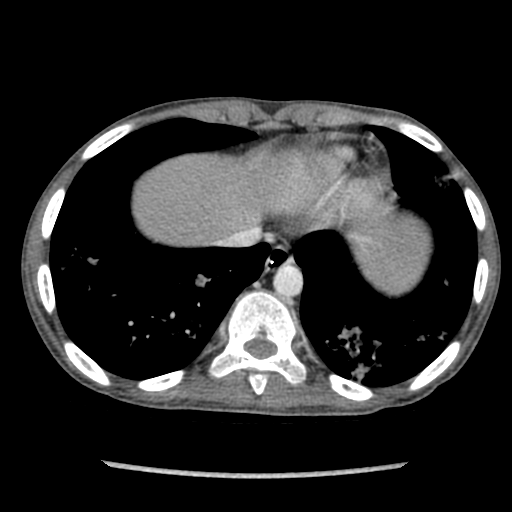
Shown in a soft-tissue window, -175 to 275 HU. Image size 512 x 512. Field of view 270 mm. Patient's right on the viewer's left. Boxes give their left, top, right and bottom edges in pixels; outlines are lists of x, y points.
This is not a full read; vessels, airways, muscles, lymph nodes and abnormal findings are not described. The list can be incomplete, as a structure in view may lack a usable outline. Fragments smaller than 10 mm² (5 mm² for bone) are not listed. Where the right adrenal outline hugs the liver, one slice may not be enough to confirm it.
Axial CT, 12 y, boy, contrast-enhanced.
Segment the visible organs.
Spinal canal at left=248, top=339, right=273, bottom=357. The right lung is at outline (176, 118) (234, 126) (249, 131) (254, 137) (211, 149) (182, 151) (164, 157) (138, 173) (131, 180) (127, 196) (133, 233) (151, 246) (174, 250) (249, 248) (265, 243) (269, 252) (259, 276) (234, 297) (205, 344) (188, 363) (152, 377) (132, 379) (103, 367) (66, 332) (58, 314) (50, 268) (52, 232) (68, 189) (89, 160) (137, 130) with a hole (88, 255) (100, 259) (96, 266) (91, 266) (84, 259) with a hole (197, 273) (212, 278) (208, 288) (193, 288) (192, 280) with a hole (172, 310) (176, 316) (167, 322) (150, 317) (158, 314) (166, 317) with a hole (186, 327) (196, 332) (194, 340) (183, 333). Left lung at outline (374, 126) (406, 136) (426, 148) (443, 165) (445, 170) (434, 174) (433, 181) (443, 191) (453, 182) (459, 187) (475, 227) (477, 246) (471, 298) (461, 324) (452, 335) (445, 329) (438, 333) (434, 331) (435, 337) (445, 343) (439, 354) (414, 375) (390, 385) (362, 382) (372, 370) (379, 375) (383, 371) (383, 361) (378, 360) (376, 354) (382, 344) (378, 339) (371, 340) (370, 349) (361, 349) (364, 331) (359, 325) (349, 327) (344, 323) (335, 336) (344, 342) (336, 347) (331, 347) (328, 339) (323, 341) (334, 352) (343, 349) (348, 360) (354, 362) (349, 376) (339, 375) (326, 364) (300, 318) (304, 274) (294, 258) (296, 246) (304, 237) (330, 233) (345, 247) (349, 263) (360, 278) (382, 298) (391, 301) (407, 298) (424, 281) (438, 248) (436, 233) (424, 214) (403, 203) (403, 196) (394, 184) (388, 149) (371, 129) with a hole (420, 333) (430, 335) (424, 342) (417, 342) (415, 339). Heart at outline (319, 132) (360, 134) (377, 140) (387, 153) (390, 170) (389, 179) (381, 192) (352, 204) (318, 202) (302, 194) (290, 178) (288, 154) (300, 138). The esophagus is at left=266, top=245, right=289, bottom=272. Liver at outline (282, 149) (285, 150) (287, 179) (308, 202) (324, 207) (390, 204) (412, 213) (426, 225) (431, 237) (430, 255) (423, 274) (410, 290) (393, 296) (375, 287) (360, 269) (345, 236) (327, 222) (313, 217) (275, 217) (212, 243) (193, 246) (153, 241) (136, 226) (131, 210) (132, 191) (136, 181) (154, 166) (189, 153) (252, 156). The bones are at left=37, top=265, right=54, bottom=311; outline (60, 189) (63, 190) (63, 199) (51, 231) (49, 235) (45, 237) (42, 234) (41, 228) (44, 212) (52, 196); outline (67, 343) (73, 344) (89, 357) (103, 371) (108, 383) (100, 383) (82, 372) (68, 357) (65, 350) (65, 345); outline (126, 124) (130, 126) (126, 133) (94, 155) (86, 158) (83, 157) (83, 154) (86, 149) (94, 141) (107, 132); outline (177, 371) (182, 372) (180, 380) (176, 384) (163, 390) (148, 391) (139, 386) (139, 384) (145, 380); outline (255, 292) (274, 297) (287, 310) (295, 329) (290, 348) (305, 371) (305, 377) (301, 381) (292, 383) (278, 371) (254, 367) (235, 369) (219, 377) (210, 374) (210, 365) (228, 344) (228, 327) (236, 306) (245, 296) with a hole (261, 324) (267, 329) (267, 337) (277, 346) (277, 352) (267, 358) (257, 359) (243, 349) (243, 344) (255, 336); left=250, top=374, right=266, bottom=393; outline (332, 375) (339, 376) (366, 388) (371, 393) (371, 395) (364, 400) (353, 400) (341, 395) (332, 388) (330, 380) (330, 376); outline (401, 124) (409, 124) (422, 129) (431, 135) (438, 142) (441, 148) (436, 151) (428, 148) (404, 133) (400, 128); outline (455, 342) (459, 344) (459, 348) (450, 364) (442, 372) (426, 384) (415, 389) (411, 389) (410, 387) (414, 380) (451, 344); outline (467, 189) (473, 192) (481, 204) (485, 219) (484, 226) (481, 229) (476, 225) (470, 209) (468, 207) (465, 196) (465, 191); left=474, top=259, right=488, bottom=302. Skin surface: outline (206, 97) (325, 100) (381, 108) (416, 120) (443, 143) (473, 179) (487, 203) (497, 234) (500, 258) (499, 283) (488, 319) (473, 351) (454, 375) (422, 399) (401, 407) (366, 415) (275, 417) (141, 407) (98, 393) (61, 367) (36, 329) (22, 287) (22, 247) (28, 222) (40, 196) (60, 169) (85, 144) (114, 123) (153, 106).